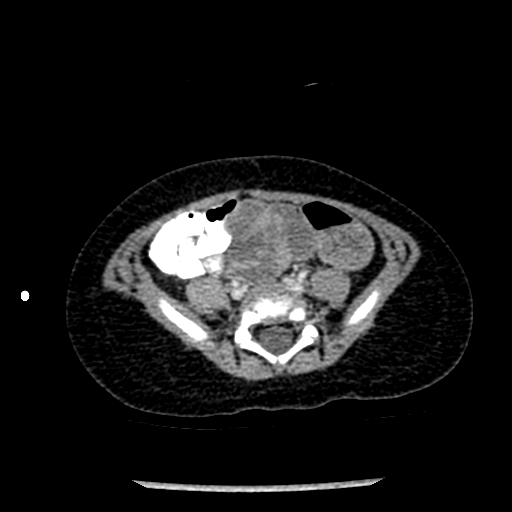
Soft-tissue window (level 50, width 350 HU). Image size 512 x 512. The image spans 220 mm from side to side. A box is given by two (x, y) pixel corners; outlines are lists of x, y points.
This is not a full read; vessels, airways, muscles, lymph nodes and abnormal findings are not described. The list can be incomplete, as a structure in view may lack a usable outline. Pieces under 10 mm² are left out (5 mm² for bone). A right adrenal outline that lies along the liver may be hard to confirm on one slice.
CT, axial slice, girl, younger than 2 years, with intravenous and oral contrast.
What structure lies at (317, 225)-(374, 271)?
Large bowel.
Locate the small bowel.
Outline (229, 196) (287, 204) (320, 200) (346, 210) (358, 220) (328, 231) (317, 241) (313, 257) (293, 264) (279, 278) (256, 286) (210, 275) (182, 280) (158, 268) (149, 254) (157, 230) (186, 210) (207, 206).
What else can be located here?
Bone: outline (161, 300) (164, 300) (177, 312) (197, 325) (205, 333) (206, 336) (199, 340) (190, 336) (163, 312) (160, 306); outline (262, 299) (270, 300) (273, 303) (284, 301) (288, 302) (284, 313) (279, 313) (274, 316) (267, 315) (247, 327) (250, 340) (268, 353) (276, 357) (285, 354) (299, 341) (302, 337) (302, 332) (307, 325) (313, 326) (317, 332) (317, 335) (312, 339) (313, 341) (311, 343) (299, 349) (283, 363) (277, 359) (272, 362) (256, 351) (241, 347) (235, 340) (235, 333) (241, 325) (243, 313) (245, 311) (253, 311) (256, 313) (257, 310) (254, 307); (290, 308)-(304, 320); (350, 292)-(377, 323)
Body surface (skin): outline (254, 155) (302, 157) (343, 170) (397, 199) (437, 231) (459, 261) (472, 300) (472, 324) (467, 345) (445, 376) (419, 391) (390, 399) (346, 400) (302, 410) (253, 411) (189, 419) (132, 409) (112, 397) (89, 375) (76, 356) (68, 335) (66, 293) (75, 260) (94, 229) (129, 194) (166, 172) (205, 160)